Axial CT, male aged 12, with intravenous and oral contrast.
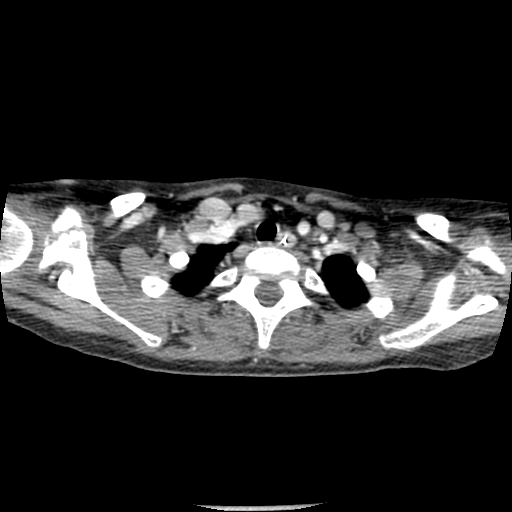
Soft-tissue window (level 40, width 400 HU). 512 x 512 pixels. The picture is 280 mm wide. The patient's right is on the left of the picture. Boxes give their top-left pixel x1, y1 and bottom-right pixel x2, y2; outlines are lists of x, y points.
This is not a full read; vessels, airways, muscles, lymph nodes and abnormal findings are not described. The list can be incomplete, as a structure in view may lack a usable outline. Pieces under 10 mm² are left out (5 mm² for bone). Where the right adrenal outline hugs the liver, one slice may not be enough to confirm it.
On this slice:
- Spinal canal: outline [265, 282, 274, 283, 280, 289, 280, 295, 278, 299, 271, 305, 262, 304, 256, 296, 256, 288, 260, 284]
- Right lung: outline [223, 244, 231, 244, 233, 246, 231, 249, 224, 253, 213, 267, 211, 271, 211, 278, 205, 285, 195, 293, 191, 294, 186, 294, 174, 286, 174, 277, 188, 269, 191, 260, 197, 254, 198, 249, 201, 246, 218, 246]
- Left lung: outline [334, 255, 346, 256, 352, 261, 355, 266, 355, 271, 367, 292, 367, 297, 364, 300, 354, 305, 344, 306, 332, 296, 326, 287, 322, 267, 325, 259]
- Esophagus: x1=279 y1=235 x2=289 y2=246
- Bones: outline [5, 209, 26, 224, 31, 232, 32, 244, 26, 258, 18, 266, 3, 273, 1, 271, 0, 265, 0, 246, 2, 238, 2, 221, 4, 219]; outline [67, 208, 74, 210, 79, 215, 82, 226, 79, 228, 72, 226, 65, 232, 68, 234, 70, 230, 82, 230, 86, 235, 86, 255, 93, 274, 95, 292, 100, 301, 132, 325, 160, 338, 157, 345, 148, 345, 125, 324, 91, 305, 88, 301, 73, 298, 64, 293, 58, 287, 58, 280, 63, 271, 73, 272, 74, 265, 69, 260, 57, 260, 42, 268, 39, 266, 43, 259, 46, 238, 47, 243, 51, 245, 63, 233, 62, 231, 53, 231, 52, 224]; outline [137, 192, 143, 195, 142, 202, 123, 215, 115, 215, 111, 201, 120, 195]; outline [146, 276, 156, 276, 166, 283, 165, 289, 157, 297, 151, 297, 143, 291, 142, 281]; x1=169 y1=251 x2=188 y2=268; x1=212 y1=268 x2=237 y2=285; outline [244, 275, 257, 277, 259, 282, 255, 286, 253, 294, 258, 302, 266, 308, 273, 307, 283, 297, 283, 289, 280, 282, 286, 278, 295, 280, 303, 295, 309, 301, 309, 304, 290, 310, 278, 321, 272, 330, 268, 345, 265, 348, 259, 345, 258, 328, 252, 314, 233, 299, 218, 299, 235, 288]; outline [261, 247, 274, 247, 291, 254, 296, 259, 296, 263, 299, 267, 299, 270, 294, 272, 289, 269, 277, 273, 268, 273, 261, 272, 255, 269, 249, 269, 246, 264, 247, 256, 251, 252]; x1=305 y1=268 x2=324 y2=291; x1=357 y1=260 x2=376 y2=281; outline [375, 295, 378, 297, 386, 296, 390, 299, 391, 302, 391, 310, 382, 318, 377, 317, 368, 306, 369, 302]; outline [450, 274, 453, 281, 451, 291, 446, 299, 445, 308, 447, 310, 457, 311, 476, 294, 490, 295, 497, 301, 496, 308, 485, 313, 463, 317, 413, 347, 386, 347, 379, 338, 404, 330, 422, 320, 431, 310, 438, 284]; outline [425, 214, 440, 215, 446, 219, 448, 223, 446, 233, 447, 237, 450, 240, 439, 239, 419, 225, 418, 218, 421, 215]; outline [481, 246, 487, 246, 490, 248, 491, 251, 502, 262, 506, 271, 496, 271, 482, 260, 473, 259, 468, 256, 468, 254, 472, 250]
- Skin surface: outline [224, 177, 271, 179, 377, 198, 454, 197, 500, 204, 510, 214, 510, 301, 491, 351, 475, 363, 449, 370, 402, 368, 299, 377, 186, 375, 142, 369, 55, 344, 20, 327, 8, 315, 1, 300, 1, 209, 16, 186, 70, 178, 185, 182]